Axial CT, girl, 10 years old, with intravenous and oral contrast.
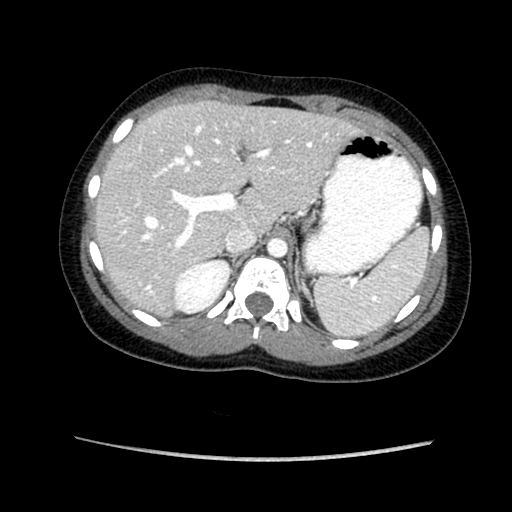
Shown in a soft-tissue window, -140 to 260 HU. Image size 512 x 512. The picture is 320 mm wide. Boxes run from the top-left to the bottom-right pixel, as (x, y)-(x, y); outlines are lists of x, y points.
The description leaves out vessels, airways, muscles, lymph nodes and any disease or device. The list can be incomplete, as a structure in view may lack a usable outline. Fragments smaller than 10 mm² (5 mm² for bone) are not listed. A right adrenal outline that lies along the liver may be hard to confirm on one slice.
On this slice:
| Structure | Location |
|---|---|
| Liver | outline (197, 101) (314, 112) (337, 118) (359, 131) (337, 150) (307, 205) (298, 210) (282, 211) (265, 233) (241, 240) (183, 269) (171, 285) (172, 311) (166, 316) (159, 316) (130, 300) (108, 270) (96, 232) (99, 191) (113, 155) (140, 124) (161, 110); about 128.5 cm² on this slice |
| Right kidney | outline (214, 259) (226, 260) (229, 264) (229, 278) (222, 291) (214, 301) (200, 311) (194, 313) (177, 311) (174, 307) (173, 294) (179, 275) (194, 264); about 8.9 cm² on this slice |
| Right adrenal gland | outline (226, 252) (231, 255) (240, 252) (241, 254) (239, 254) (236, 257) (234, 264) (232, 265) (232, 258) (230, 256) (219, 256) (220, 254) |
| Spinal canal | outline (253, 293) (266, 294) (271, 300) (271, 306) (269, 310) (262, 315) (254, 315) (246, 305) (246, 300) (248, 296) |
| Left adrenal gland | (294, 247)-(305, 291) |
| Stomach | outline (361, 134) (387, 142) (410, 161) (423, 189) (419, 214) (407, 233) (371, 266) (348, 274) (311, 275) (304, 269) (302, 247) (320, 221) (324, 182) (341, 149); about 45.2 cm² on this slice |
| Pancreas | (302, 216)-(316, 237) |
| Spleen | outline (421, 226) (428, 228) (427, 258) (423, 276) (410, 297) (374, 331) (352, 337) (330, 332) (322, 323) (316, 307) (316, 281) (325, 276) (353, 280) (365, 277); about 26.0 cm² on this slice |
| Skeleton | (88, 175)-(100, 197); (89, 242)-(103, 270); outline (128, 119) (132, 120) (131, 128) (118, 142) (115, 142) (113, 140) (113, 136) (116, 130) (124, 121); (132, 310)-(160, 326); outline (258, 257) (271, 259) (280, 266) (288, 286) (288, 302) (296, 300) (299, 304) (301, 317) (299, 321) (293, 318) (287, 308) (285, 309) (288, 324) (286, 330) (278, 329) (274, 322) (263, 318) (273, 307) (273, 300) (264, 291) (255, 290) (246, 296) (244, 303) (252, 315) (250, 318) (237, 317) (229, 323) (224, 322) (228, 316) (228, 311) (234, 304) (235, 296) (220, 313) (212, 318) (207, 316) (208, 312) (225, 297) (228, 290) (234, 294) (234, 287) (245, 265) (251, 259); (254, 329)-(258, 337); (332, 339)-(358, 349); outline (417, 295) (419, 296) (419, 300) (416, 306) (405, 317) (398, 321) (395, 321) (399, 311) (413, 297); (422, 168)-(436, 194); (431, 225)-(442, 251) |
| Outer skin contour | outline (199, 66) (273, 76) (328, 76) (352, 80) (389, 95) (422, 124) (453, 177) (465, 211) (471, 246) (471, 280) (465, 314) (453, 338) (434, 357) (409, 371) (383, 379) (322, 383) (249, 369) (193, 371) (169, 367) (119, 351) (87, 327) (64, 278) (58, 250) (60, 214) (70, 178) (96, 133) (135, 90) (167, 72) |